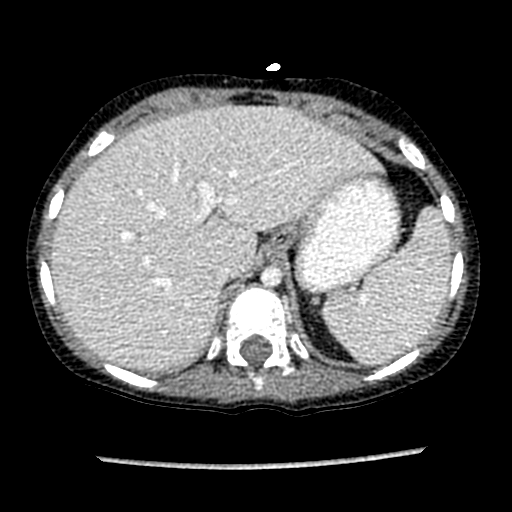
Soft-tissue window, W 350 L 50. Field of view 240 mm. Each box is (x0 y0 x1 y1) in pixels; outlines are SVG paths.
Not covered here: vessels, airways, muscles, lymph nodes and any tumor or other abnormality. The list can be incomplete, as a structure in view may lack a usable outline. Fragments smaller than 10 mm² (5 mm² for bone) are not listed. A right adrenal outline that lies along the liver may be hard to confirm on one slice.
Axial CT image, female, 5 years old, with intravenous and oral contrast.
Structures:
- Liver: outline M224 106L278 107L301 114L363 146L381 162L382 172L362 175L336 187L321 196L296 221L265 231L258 238L250 264L220 288L209 339L190 361L172 369L140 368L117 361L82 336L68 317L56 291L53 248L65 200L79 175L134 130L177 114Z
- Spinal canal: outline M251 338H262L268 341L270 344L267 356L262 362L257 365L248 361L245 358L242 350L243 345L247 340Z
- Esophagus: outline M283 228H293L297 233V240L294 243L283 246L270 245L268 243L270 235L276 230Z
- Stomach: outline M369 177L386 181L396 195L400 227L394 249L379 265L342 289L328 293L304 290L296 280L295 264L320 201L341 186Z
- Spleen: outline M427 206H435L441 212L450 248L449 276L437 317L428 333L410 350L385 361L362 362L347 352L329 332L323 315L324 302L355 293L368 271L396 256L409 240Z
- Bones: (40 262 54 303); (49 190 63 217); (88 132 113 155); outline M107 364L119 367L138 376L151 380L155 383L151 387L131 384L110 373L106 368Z; (208 338 219 358); outline M253 287L270 291L280 300L283 307L285 347L289 357L285 365L267 367L264 365L273 350L271 342L259 333H252L239 344V353L246 365H235L228 360L227 332L235 325L234 322H230L231 306L237 297Z; (291 334 307 357); outline M413 351L417 352L416 356L411 362L401 369L380 378L366 379L369 376L373 375L381 369L392 364L401 357Z; (400 140 424 168); (440 195 454 221); (450 253 463 295)
- Skin surface: outline M187 73L340 78L385 95L413 118L457 180L469 205L479 244V290L473 318L463 342L443 368L410 389L357 407L306 411H203L164 407L124 397L79 377L57 358L34 313L26 270L28 229L40 191L68 145L104 104L138 84Z